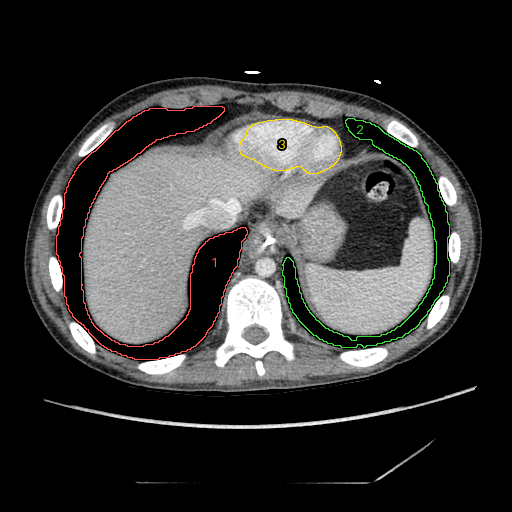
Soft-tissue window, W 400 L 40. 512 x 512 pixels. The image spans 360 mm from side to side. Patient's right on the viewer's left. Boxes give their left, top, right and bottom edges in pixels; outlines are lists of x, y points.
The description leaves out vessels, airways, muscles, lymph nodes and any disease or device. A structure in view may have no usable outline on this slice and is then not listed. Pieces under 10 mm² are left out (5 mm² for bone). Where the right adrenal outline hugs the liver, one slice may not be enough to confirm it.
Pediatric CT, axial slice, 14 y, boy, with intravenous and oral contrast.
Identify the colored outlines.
1: right lung
2: left lung
3: heart
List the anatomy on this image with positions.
Right lung: outline (193, 106) (222, 106) (224, 111) (194, 131) (157, 139) (110, 171) (89, 208) (79, 255) (83, 301) (91, 321) (120, 344) (142, 346) (161, 340) (188, 313) (190, 273) (198, 249) (209, 238) (240, 227) (245, 227) (247, 234) (241, 242) (237, 266) (225, 286) (219, 312) (205, 336) (190, 349) (168, 357) (134, 359) (101, 345) (68, 309) (64, 276) (56, 254) (64, 193) (78, 165) (133, 116) (149, 108) (183, 110)
Liver: outline (160, 152) (223, 156) (286, 188) (319, 181) (323, 183) (298, 217) (278, 214) (274, 201) (268, 197) (254, 197) (245, 203) (233, 225) (204, 235) (196, 244) (187, 265) (184, 313) (158, 337) (130, 343) (107, 333) (90, 311) (84, 281) (84, 240) (94, 205) (109, 178) (120, 169)
Heart: outline (275, 119) (292, 119) (316, 127) (331, 128) (340, 141) (339, 158) (323, 171) (308, 173) (300, 166) (274, 170) (242, 155) (239, 144) (247, 129) (257, 122)
Vertebral canal: left=245, top=325, right=265, bottom=343
Esophagus: left=245, top=219, right=286, bottom=257
Left lung: outline (347, 118) (370, 122) (421, 155) (437, 183) (449, 224) (449, 275) (427, 314) (402, 337) (365, 347) (360, 344) (341, 347) (327, 343) (313, 335) (298, 320) (290, 308) (284, 287) (282, 264) (285, 258) (293, 261) (299, 291) (309, 311) (326, 328) (355, 340) (357, 336) (379, 336) (393, 330) (418, 307) (434, 277) (436, 242) (428, 206) (414, 174) (399, 159) (374, 146) (370, 139) (355, 137) (346, 126)
Stomach: left=291, top=199, right=345, bottom=262
Spleen: outline (416, 217) (427, 222) (432, 257) (427, 285) (412, 310) (397, 323) (374, 333) (349, 333) (329, 326) (310, 299) (305, 264) (314, 263) (338, 271) (399, 266) (404, 241) (410, 234) (410, 222)
Large bowel: left=360, top=158, right=403, bottom=202
Bone: left=47, top=196, right=61, bottom=228; left=49, top=258, right=61, bottom=290; outline (71, 323) (79, 325) (91, 338) (95, 350) (93, 353) (84, 349) (74, 339) (70, 329); outline (103, 125) (108, 127) (110, 130) (109, 133) (100, 143) (89, 152) (84, 155) (80, 155) (79, 152) (82, 144) (98, 128); outline (179, 355) (184, 356) (180, 364) (172, 370) (162, 374) (150, 374) (140, 369) (139, 367) (141, 364) (145, 362) (162, 360); outline (248, 278) (261, 280) (276, 292) (281, 312) (281, 334) (283, 339) (292, 346) (292, 358) (288, 359) (276, 350) (267, 351) (261, 357) (238, 352) (219, 366) (216, 364) (217, 351) (225, 342) (229, 330) (228, 295) (235, 285) with a hole (254, 322) (262, 325) (269, 332) (269, 336) (257, 345) (247, 342) (240, 335) (246, 326); left=255, top=361, right=264, bottom=375; left=341, top=348, right=387, bottom=366; outline (392, 121) (395, 121) (405, 127) (415, 137) (417, 143) (415, 145) (410, 145) (389, 132) (387, 128); outline (442, 296) (447, 296) (449, 299) (447, 309) (441, 318) (429, 328) (427, 326) (430, 312) (436, 302); left=439, top=177, right=456, bottom=204; left=448, top=233, right=460, bottom=262
Body surface (skin): outline (190, 76) (313, 84) (349, 90) (391, 106) (427, 133) (467, 181) (481, 222) (477, 273) (460, 314) (447, 332) (419, 355) (375, 377) (297, 390) (236, 393) (155, 391) (105, 377) (69, 355) (40, 319) (26, 284) (26, 236) (40, 190) (64, 150) (109, 102) (144, 84)